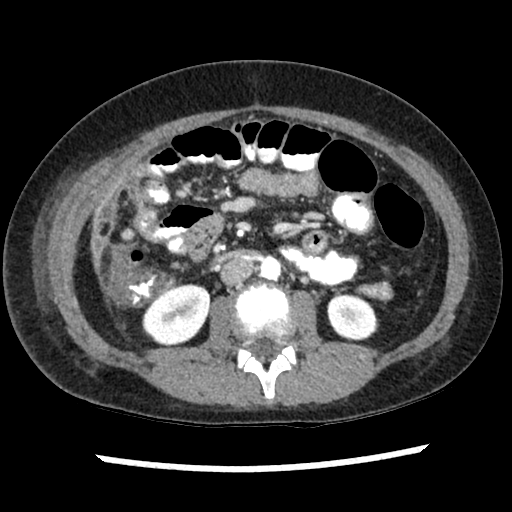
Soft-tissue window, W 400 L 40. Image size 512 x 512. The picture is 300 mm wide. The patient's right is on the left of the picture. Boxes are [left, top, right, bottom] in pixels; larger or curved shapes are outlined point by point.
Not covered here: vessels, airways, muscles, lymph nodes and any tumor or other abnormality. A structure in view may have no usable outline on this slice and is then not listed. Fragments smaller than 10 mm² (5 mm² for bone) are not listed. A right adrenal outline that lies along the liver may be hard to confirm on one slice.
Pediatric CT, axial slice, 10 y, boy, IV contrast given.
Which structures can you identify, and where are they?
- Duodenum: outline 235,248 252,248 259,250 263,254 257,256 242,254 232,257 211,267 207,265 208,261 212,257 222,252
- Small intestine: outline 262,118 303,122 328,130 337,137 355,142 369,154 379,171 379,181 369,197 374,219 370,232 357,235 338,225 330,209 335,195 321,184 320,193 315,197 285,198 252,193 256,200 254,207 242,213 227,211 224,214 226,225 223,232 213,243 209,255 201,261 150,243 134,230 131,219 135,207 127,184 136,167 147,156 169,138 189,128 208,123 229,127 238,119 with a hole 278,157 286,168 283,171 274,173 258,167 242,170 237,175 236,184 247,193 224,201 218,208 177,201 169,195 164,181 166,175 186,165 210,164 229,170 244,159 267,165; [301, 230, 329, 254]
- Large intestine: outline 117,242 143,244 149,250 152,264 174,276 177,280 176,283 161,291 140,309 126,310 117,307 111,301 107,289 112,248; outline 282,244 296,245 300,247 305,254 310,256 323,255 329,248 335,248 345,255 358,254 362,260 362,267 354,278 345,283 332,286 321,285 279,255 276,248; [352, 279, 394, 302]; outline 388,180 392,180 405,188 425,209 425,232 420,245 415,249 402,249 390,243 382,235 378,226 371,197 374,190
- Right kidney: outline 183,284 200,285 207,291 210,299 207,316 200,329 186,341 169,345 159,343 144,329 144,312 160,294
- Left kidney: [327, 294, 378, 340]
- Bones: [236, 284, 288, 332]; outline 289,346 291,346 294,350 295,363 291,362 290,369 284,370 277,375 274,383 274,395 273,397 268,398 264,393 264,389 259,378 253,372 244,371 242,366 238,366 238,353 241,349 248,351 261,364 262,369 267,372 270,369 272,361 282,352 283,349
- Skin surface: outline 225,60 300,62 344,72 378,85 425,115 454,144 472,169 487,197 499,235 503,267 501,300 491,332 479,353 459,376 437,393 397,409 339,423 260,427 184,425 103,409 69,395 37,367 22,346 1,295 1,242 16,202 36,167 79,120 117,94 167,72